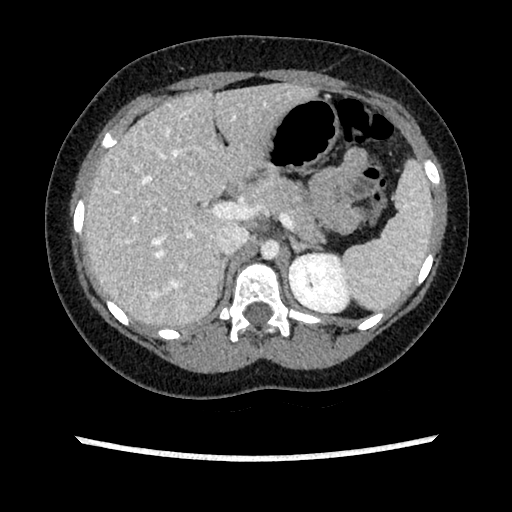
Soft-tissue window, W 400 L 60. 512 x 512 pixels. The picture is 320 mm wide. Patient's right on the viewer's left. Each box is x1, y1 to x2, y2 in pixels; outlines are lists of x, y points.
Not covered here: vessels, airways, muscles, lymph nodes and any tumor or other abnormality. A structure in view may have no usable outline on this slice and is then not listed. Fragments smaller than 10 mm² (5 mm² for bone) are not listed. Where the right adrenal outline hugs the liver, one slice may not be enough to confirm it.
Axial CT image, 10-year-old girl, contrast-enhanced.
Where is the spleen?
Outline [409, 157, 420, 163, 431, 189, 433, 225, 429, 247, 417, 275, 394, 301, 378, 311, 364, 309, 355, 303, 351, 295, 342, 255, 355, 244, 377, 238, 387, 221, 398, 212, 394, 197, 404, 161]; 29.4 cm².
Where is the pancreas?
Outline [271, 174, 287, 178, 306, 193, 315, 220, 326, 239, 322, 246, 314, 245, 302, 239, 298, 235, 288, 213, 281, 212, 275, 218, 266, 206, 250, 206, 245, 203, 241, 190, 254, 180]; 11.1 cm².
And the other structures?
- Liver: outline [271, 83, 296, 83, 319, 91, 297, 101, 278, 118, 265, 144, 263, 167, 239, 190, 209, 203, 209, 211, 224, 221, 216, 234, 219, 256, 216, 299, 212, 310, 203, 318, 181, 327, 155, 328, 136, 320, 106, 295, 88, 260, 84, 241, 86, 196, 96, 167, 133, 124, 172, 98, 194, 90, 220, 92]; 123.7 cm²
- Right adrenal gland: x1=218 y1=258 x2=228 y2=298
- Spinal canal: x1=243 y1=301 x2=273 y2=324
- Stomach: outline [311, 98, 323, 99, 334, 108, 339, 123, 336, 142, 321, 158, 301, 169, 281, 171, 266, 167, 264, 159, 266, 146, 275, 125, 291, 107]; 15.8 cm²
- Left kidney: outline [316, 252, 330, 252, 339, 256, 341, 260, 350, 295, 348, 305, 341, 311, 320, 312, 309, 309, 298, 302, 290, 289, 288, 274, 292, 261, 300, 255]; 12.0 cm²
- Left adrenal gland: x1=292 y1=243 x2=309 y2=253
- Small intestine: outline [355, 145, 365, 146, 376, 152, 384, 166, 363, 203, 367, 220, 353, 233, 344, 236, 327, 231, 319, 225, 309, 194, 308, 181, 312, 174, 328, 165, 337, 167, 343, 161, 344, 153]; 17.4 cm²
- Large intestine: x1=334 y1=96 x2=395 y2=144; outline [381, 175, 384, 175, 387, 178, 389, 184, 388, 203, 387, 206, 381, 211, 377, 224, 374, 227, 372, 227, 369, 224, 369, 215, 365, 203]; 11.2 cm²
- Bones: x1=73 y1=201 x2=84 y2=231; x1=102 y1=133 x2=116 y2=147; x1=108 y1=301 x2=128 y2=324; x1=158 y1=329 x2=179 y2=339; outline [254, 264, 266, 266, 275, 274, 279, 298, 288, 312, 293, 310, 312, 315, 319, 321, 307, 323, 291, 317, 288, 313, 285, 318, 289, 332, 287, 335, 283, 335, 277, 326, 268, 323, 274, 312, 271, 305, 262, 300, 255, 300, 248, 303, 242, 310, 242, 315, 249, 323, 236, 332, 237, 339, 232, 341, 230, 338, 232, 317, 224, 319, 220, 317, 220, 314, 224, 308, 229, 310, 234, 302, 238, 276, 248, 266]; x1=359 y1=313 x2=382 y2=329; x1=418 y1=255 x2=432 y2=282; x1=425 y1=161 x2=439 y2=183
- Skin surface: outline [242, 34, 310, 38, 352, 46, 381, 58, 404, 75, 443, 120, 461, 154, 469, 196, 467, 248, 459, 277, 439, 312, 413, 344, 379, 372, 350, 385, 325, 391, 264, 389, 218, 399, 171, 397, 145, 389, 116, 372, 96, 354, 71, 321, 56, 291, 48, 263, 44, 232, 46, 194, 58, 152, 70, 129, 118, 71, 150, 52, 174, 44]